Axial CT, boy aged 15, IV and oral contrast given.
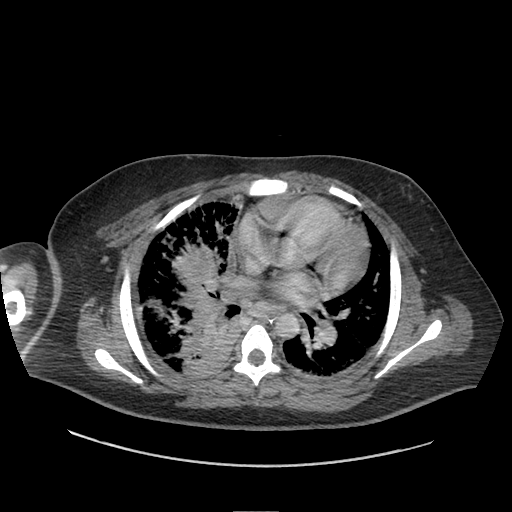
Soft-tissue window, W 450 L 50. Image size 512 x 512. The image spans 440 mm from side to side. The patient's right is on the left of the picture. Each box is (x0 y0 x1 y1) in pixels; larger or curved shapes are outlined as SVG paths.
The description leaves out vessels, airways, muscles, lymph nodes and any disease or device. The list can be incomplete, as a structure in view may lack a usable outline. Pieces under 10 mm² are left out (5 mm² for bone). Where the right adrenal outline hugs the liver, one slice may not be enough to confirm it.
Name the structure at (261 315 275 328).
Esophagus.
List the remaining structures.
Spinal canal: (249 349 264 363)
Right lung: outline M159 235L163 236L161 242L170 252L168 254L163 251L161 256L169 263L170 272L179 286L173 288L172 291L176 294V296L168 306L160 298L152 295H149L142 300L138 285L141 268L144 263V257L152 241Z; outline M150 315L154 316L157 321H160L167 327L168 334L177 338L178 341L171 351L160 354L152 346L146 334V323L148 320L147 318Z; outline M211 202L228 204L236 210L235 218L229 223L224 218L219 220L216 219L213 223L215 232L213 237L210 239L205 240L201 236L200 231L196 228L194 230L196 233L195 238H188L184 235L182 243L176 244L177 238L171 234L167 228L185 214L188 215L197 208Z; (179 308 187 316); (227 226 230 230)
Left lung: outline M364 217L377 228L389 253V299L385 323L377 340L357 360L325 375L306 371L286 359L283 345L297 336L310 359L317 350H325L335 343L338 337L335 322L344 320L350 309L347 307L332 315L325 303L351 289L368 268L372 245Z
Heart: outline M285 193L315 194L337 202L354 212L365 228L368 258L362 276L352 287L319 305L291 306L284 299L275 297L239 295L230 285L237 266L236 229L241 217L254 203Z
Bones: (4 290 28 325); (6 280 13 287); outline M97 349L105 350L121 367L140 379L141 382L138 383L134 381L129 376L117 369L104 367L95 356V352Z; outline M126 271L129 279L130 303L135 330L143 353L149 365L155 373L148 369L139 360L129 344L121 322V315L119 309V295L122 284L125 279Z; outline M195 197V200L174 218L164 225L156 228V226L164 217L178 204Z; outline M257 324L265 330L271 341V362L278 366L279 370L277 372L266 373L260 378L256 385L249 376L236 371L234 369V366L242 359V340L248 330L252 326Z with a hole M255 347L259 348L266 357L265 361L257 367L251 365L247 361L248 354Z; (250 179 286 195); outline M331 187L337 188L352 195L360 205L349 202L331 193L329 190Z; outline M436 320L440 321L441 328L439 333L433 339H429L418 344L381 375L378 377L375 376L386 366L391 359L394 358L400 352L415 344L422 337L429 326Z; outline M393 251L397 259L401 279L399 312L393 333L385 347L380 353H378L384 339L390 307V268L391 256Z
Skin surface: outline M171 154H326L372 162L411 178L438 208L489 288L501 313L497 339L477 382L468 389L369 425L300 431H236L131 417L34 377L22 360L6 314L1 293L0 249L18 242H43L59 211L81 190L121 166Z